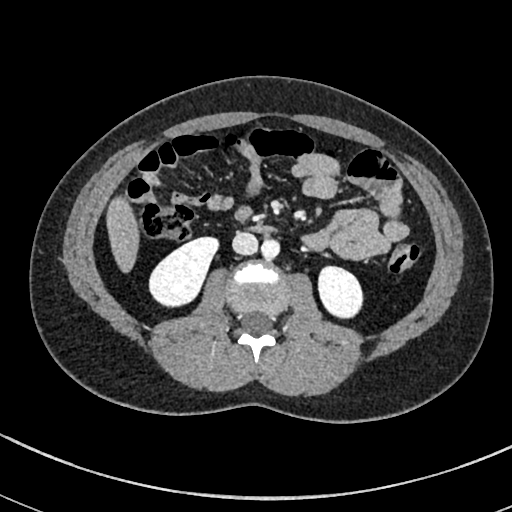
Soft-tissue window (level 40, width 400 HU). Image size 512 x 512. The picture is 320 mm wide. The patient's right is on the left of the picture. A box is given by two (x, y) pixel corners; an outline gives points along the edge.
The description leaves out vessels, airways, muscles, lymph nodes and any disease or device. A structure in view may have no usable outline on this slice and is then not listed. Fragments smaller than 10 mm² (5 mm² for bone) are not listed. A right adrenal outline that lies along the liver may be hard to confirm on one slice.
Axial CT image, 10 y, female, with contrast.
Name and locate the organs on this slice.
Liver at outline (118, 194) (122, 194) (127, 199) (137, 224) (140, 238) (135, 262) (133, 267) (126, 273) (123, 273) (118, 268) (110, 247) (106, 227) (106, 211) (109, 202). Small intestine: outline (187, 133) (215, 134) (220, 140) (220, 146) (215, 150) (199, 152) (186, 158) (182, 157) (173, 168) (169, 166) (161, 167) (157, 173) (161, 184) (154, 185) (151, 188) (155, 200) (139, 203) (132, 202) (126, 195) (125, 185) (136, 173) (137, 163) (140, 159) (162, 142); outline (174, 189) (189, 197) (199, 196) (205, 190) (208, 190) (217, 194) (231, 196) (234, 198) (234, 201) (229, 209) (216, 211) (209, 209) (205, 203) (202, 205) (193, 205) (186, 201) (170, 201) (170, 196); outline (259, 126) (293, 129) (311, 135) (316, 143) (315, 151) (339, 163) (339, 182) (335, 194) (328, 199) (305, 195) (301, 190) (301, 183) (306, 177) (304, 175) (296, 177) (290, 170) (295, 160) (289, 156) (276, 155) (265, 158) (259, 164) (263, 189) (255, 198) (248, 198) (245, 189) (250, 177) (249, 161) (246, 155) (236, 151) (235, 148) (242, 147) (248, 139) (248, 132); outline (367, 147) (383, 152) (403, 180) (399, 219) (408, 225) (409, 233) (395, 241) (389, 252) (359, 261) (343, 259) (329, 248) (310, 251) (299, 236) (322, 230) (334, 213) (342, 208) (374, 210) (379, 220) (378, 232) (383, 232) (387, 218) (379, 210) (378, 201) (349, 182) (344, 174) (350, 158). Large intestine: outline (147, 202) (158, 202) (163, 204) (182, 203) (192, 207) (196, 213) (196, 218) (189, 225) (193, 235) (182, 242) (166, 238) (146, 237) (138, 224) (137, 214) (142, 205); (224, 133)-(244, 145); (325, 148)-(337, 157); outline (399, 242) (417, 243) (421, 246) (422, 252) (418, 259) (410, 268) (400, 274) (394, 275) (389, 273) (386, 267) (394, 247). The right kidney is at outline (203, 236) (215, 237) (219, 241) (219, 247) (209, 265) (199, 293) (189, 303) (181, 306) (161, 305) (154, 299) (148, 287) (153, 269) (176, 248). Duodenum: (244, 225)-(278, 233). Left kidney: outline (330, 265) (341, 267) (350, 272) (356, 277) (361, 287) (363, 304) (359, 311) (350, 318) (342, 319) (333, 316) (327, 311) (320, 299) (317, 287) (318, 274) (322, 268). Skeleton at outline (257, 264) (260, 264) (263, 267) (272, 270) (277, 275) (277, 278) (272, 282) (247, 281) (241, 283) (235, 279) (235, 275) (238, 271) (248, 265); outline (243, 334) (248, 334) (254, 338) (258, 338) (263, 335) (269, 335) (275, 341) (272, 345) (263, 346) (259, 352) (258, 358) (255, 359) (251, 347) (247, 344) (239, 342) (239, 339). The outer skin contour is at outline (240, 76) (310, 80) (378, 106) (411, 126) (437, 148) (473, 195) (491, 246) (491, 314) (483, 341) (469, 366) (451, 386) (423, 405) (393, 417) (358, 423) (311, 421) (256, 406) (198, 415) (150, 413) (112, 403) (92, 393) (75, 381) (46, 348) (32, 314) (29, 267) (40, 216) (60, 180) (94, 143) (134, 113) (172, 94).